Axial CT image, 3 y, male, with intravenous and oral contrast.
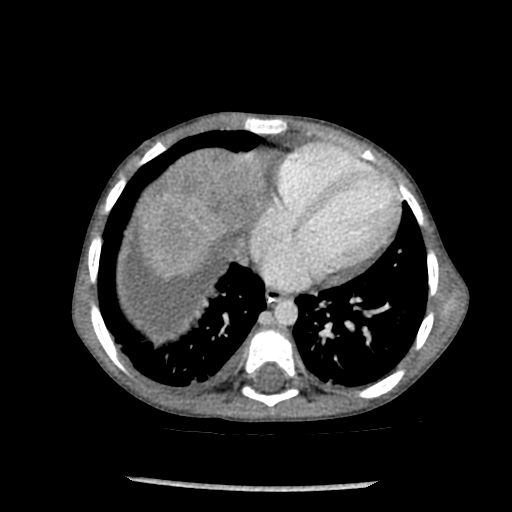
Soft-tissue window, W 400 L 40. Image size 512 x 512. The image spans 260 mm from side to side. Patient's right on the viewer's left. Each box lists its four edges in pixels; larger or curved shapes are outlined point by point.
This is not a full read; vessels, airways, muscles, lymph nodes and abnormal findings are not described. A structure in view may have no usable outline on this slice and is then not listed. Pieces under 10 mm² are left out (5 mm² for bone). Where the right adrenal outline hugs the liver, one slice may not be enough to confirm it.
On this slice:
Right lung at outline (213, 129) (247, 130) (265, 138) (267, 144) (249, 151) (234, 152) (218, 147) (191, 151) (143, 189) (123, 231) (117, 254) (115, 287) (118, 302) (131, 324) (155, 346) (160, 346) (178, 339) (197, 325) (209, 299) (218, 294) (216, 283) (219, 278) (232, 262) (236, 262) (251, 268) (261, 278) (267, 306) (241, 346) (217, 373) (203, 382) (184, 387) (167, 386) (137, 371) (106, 327) (98, 305) (96, 285) (101, 235) (108, 214) (140, 166) (178, 140). Liver at outline (205, 149) (259, 156) (267, 173) (267, 200) (253, 218) (242, 247) (223, 264) (192, 319) (172, 338) (155, 342) (130, 320) (120, 300) (116, 277) (120, 247) (143, 192) (177, 160). The heart is at outline (318, 141) (351, 152) (386, 176) (401, 198) (399, 222) (387, 247) (358, 274) (323, 289) (286, 293) (269, 287) (261, 279) (250, 250) (250, 233) (254, 222) (271, 200) (283, 160) (297, 147). Spinal canal at outline (266, 362) (275, 363) (283, 372) (283, 384) (279, 389) (275, 391) (265, 391) (260, 389) (256, 385) (256, 371) (262, 364). Esophagus at left=266, top=289, right=287, bottom=305. Left lung: outline (404, 203) (410, 208) (421, 232) (427, 266) (425, 313) (413, 342) (397, 364) (374, 381) (351, 387) (334, 383) (331, 379) (322, 381) (307, 369) (292, 335) (298, 318) (295, 299) (301, 294) (317, 296) (320, 291) (340, 286) (369, 268) (396, 236) with a hole (355, 295) (362, 298) (358, 304) (364, 309) (378, 307) (386, 301) (391, 307) (366, 318) (359, 310) (352, 309) (349, 299) with a hole (346, 319) (355, 324) (353, 332) (343, 324) with a hole (327, 321) (333, 323) (335, 336) (322, 345) (317, 333) with a hole (364, 325) (372, 334) (368, 346) (361, 334). The bones are at left=88, top=239, right=100, bottom=280; outline (95, 308) (98, 311) (113, 344) (114, 355) (123, 368) (119, 367) (112, 360) (98, 339) (92, 322) (92, 312); left=105, top=180, right=124, bottom=210; left=141, top=143, right=164, bottom=163; outline (246, 387) (257, 394) (265, 396) (278, 395) (290, 390) (296, 390) (297, 393) (291, 397) (277, 401) (270, 406) (263, 401) (246, 395) (243, 390); outline (249, 119) (263, 121) (282, 120) (285, 122) (284, 125) (286, 127) (282, 131) (281, 130) (272, 133) (256, 132) (245, 126) (245, 122); outline (268, 331) (273, 331) (279, 334) (290, 344) (294, 372) (292, 375) (290, 375) (274, 360) (264, 361) (251, 372) (247, 370) (246, 367) (252, 339) (257, 334); outline (398, 372) (401, 372) (400, 378) (387, 391) (373, 397) (363, 397) (361, 395) (363, 392) (372, 386); left=362, top=151, right=373, bottom=159; outline (401, 187) (403, 187) (417, 203) (421, 211) (421, 223) (415, 215) (408, 201) (402, 195) (400, 191); left=417, top=315, right=432, bottom=347; left=428, top=254, right=438, bottom=293. Skin surface at outline (224, 112) (298, 115) (332, 122) (380, 146) (414, 180) (439, 237) (465, 284) (467, 308) (459, 329) (445, 350) (416, 381) (390, 401) (356, 415) (306, 422) (247, 423) (175, 415) (149, 405) (119, 385) (100, 366) (78, 335) (72, 318) (78, 265) (92, 217) (113, 174) (152, 137) (191, 120).